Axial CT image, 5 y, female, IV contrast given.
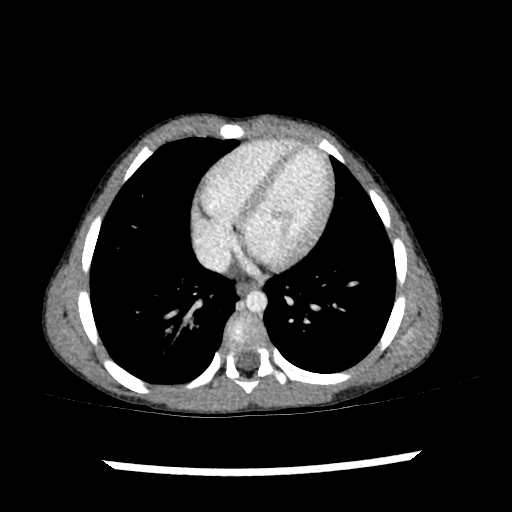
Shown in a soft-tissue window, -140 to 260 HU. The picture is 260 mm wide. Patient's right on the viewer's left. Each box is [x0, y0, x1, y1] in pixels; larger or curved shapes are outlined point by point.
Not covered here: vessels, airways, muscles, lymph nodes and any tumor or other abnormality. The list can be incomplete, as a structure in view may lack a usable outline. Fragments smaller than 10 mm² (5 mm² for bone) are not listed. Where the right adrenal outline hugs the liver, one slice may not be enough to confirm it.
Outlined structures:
Right lung: outline 191,137 237,141 199,179 189,209 189,237 198,262 233,282 238,299 223,327 221,342 202,372 181,383 150,383 120,366 106,349 92,311 90,269 100,228 123,185 160,146 with a hole 198,298 203,303 193,313 191,326 183,317
Heart: outline 257,137 300,140 326,156 334,184 329,216 315,244 280,272 240,275 209,269 197,258 192,243 191,209 196,190 215,164
Esophagus: [236, 278, 260, 296]
Spinal canal: [237, 349, 257, 369]
Left lung: outline 332,158 355,178 383,225 393,252 395,289 387,322 369,352 345,369 320,373 290,362 270,339 264,323 268,305 264,285 306,257 324,232 336,196
Skeleton: outline 81,292 85,292 89,299 97,337 95,343 93,343 87,336 79,316 78,298; outline 98,217 100,219 100,224 97,238 95,241 95,245 87,270 84,270 82,267 82,252 85,238 92,223; outline 106,361 114,363 132,376 140,380 147,391 145,393 140,393 131,390 121,384 107,370 104,364; outline 144,147 146,147 151,153 125,179 124,178 128,168; outline 216,353 220,357 220,362 218,368 211,378 207,382 198,386 192,388 187,387 208,368 214,359; [220, 125, 243, 137]; [226, 353, 238, 378]; [233, 323, 242, 340]; [235, 380, 257, 393]; outline 259,348 264,348 267,351 268,361 272,369 275,372 281,373 285,376 285,381 283,383 281,383 278,380 273,371 264,376 258,375 261,357 258,351; outline 274,349 277,350 280,355 288,362 302,370 317,374 345,374 348,377 343,381 334,384 311,384 293,380 275,362 273,355; [319, 139, 343, 161]; [370, 190, 390, 226]; outline 400,297 403,297 404,299 404,314 392,340 388,345 382,349 382,336 394,305 398,298; [394, 239, 407, 282]
Outer skin contour: outline 190,113 224,116 278,114 309,120 335,133 378,174 407,219 439,292 442,311 439,337 419,366 369,393 333,405 243,414 181,415 113,398 87,383 60,361 44,335 43,301 50,278 92,194 110,166 139,136 160,122